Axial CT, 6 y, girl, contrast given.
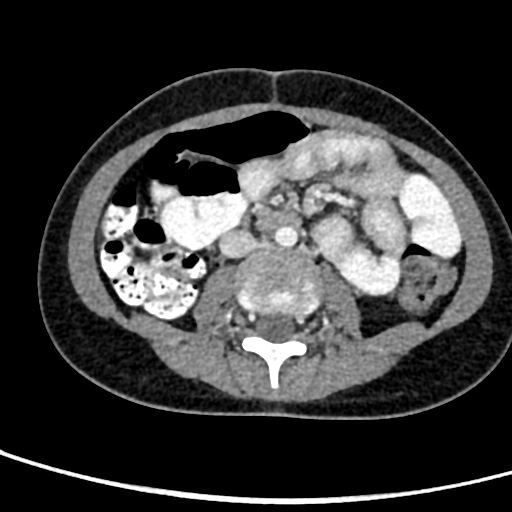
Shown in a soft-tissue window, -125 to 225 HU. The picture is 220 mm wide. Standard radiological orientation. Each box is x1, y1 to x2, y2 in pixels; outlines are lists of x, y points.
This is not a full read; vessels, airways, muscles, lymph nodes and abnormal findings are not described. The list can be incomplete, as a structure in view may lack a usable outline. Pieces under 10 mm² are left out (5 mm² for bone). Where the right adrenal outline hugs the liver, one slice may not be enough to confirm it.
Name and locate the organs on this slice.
| Structure | Location |
|---|---|
| Small intestine | outline [267, 109, 292, 112, 313, 131, 344, 130, 384, 141, 401, 168, 429, 178, 445, 195, 459, 229, 458, 252, 444, 257, 413, 240, 401, 249, 399, 276, 391, 291, 375, 295, 354, 285, 320, 251, 310, 234, 310, 228, 320, 219, 339, 213, 347, 219, 356, 238, 369, 252, 378, 258, 382, 255, 382, 250, 360, 224, 364, 200, 331, 181, 331, 176, 342, 168, 340, 164, 330, 171, 287, 181, 261, 199, 252, 201, 234, 226, 205, 246, 193, 248, 178, 242, 164, 224, 160, 208, 150, 195, 149, 182, 141, 170, 145, 152, 169, 132]; outline [265, 209, 290, 210, 296, 212, 301, 219, 300, 225, 298, 227, 282, 225, 268, 232, 259, 231, 255, 227, 255, 218, 259, 212] |
| Large intestine | outline [126, 183, 138, 189, 141, 209, 146, 204, 154, 205, 169, 235, 199, 255, 205, 264, 197, 296, 178, 318, 161, 318, 142, 306, 126, 303, 102, 265, 102, 213, 112, 193]; outline [411, 243, 417, 243, 437, 257, 451, 262, 457, 270, 454, 286, 441, 295, 422, 314, 412, 314, 402, 309, 397, 297, 402, 283, 401, 255, 405, 247] |
| Bones | outline [249, 337, 261, 338, 268, 342, 276, 344, 285, 342, 299, 342, 305, 347, 305, 350, 299, 355, 292, 355, 287, 357, 281, 363, 277, 373, 277, 383, 276, 385, 273, 385, 270, 379, 270, 369, 267, 362, 259, 354, 244, 348, 243, 342, 246, 338]; x1=274 y1=294 x2=289 y2=302 |
| Skin surface | outline [232, 67, 315, 69, 367, 82, 421, 114, 474, 168, 510, 218, 511, 228, 510, 353, 478, 384, 438, 407, 404, 418, 331, 420, 200, 415, 147, 407, 116, 396, 81, 375, 60, 354, 46, 330, 40, 311, 37, 265, 48, 216, 68, 175, 109, 126, 149, 95, 182, 78] |